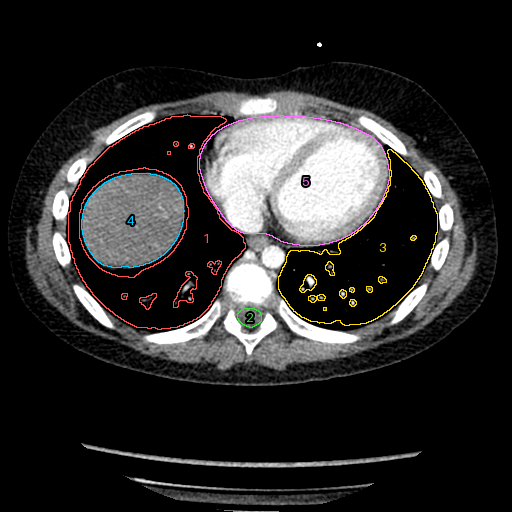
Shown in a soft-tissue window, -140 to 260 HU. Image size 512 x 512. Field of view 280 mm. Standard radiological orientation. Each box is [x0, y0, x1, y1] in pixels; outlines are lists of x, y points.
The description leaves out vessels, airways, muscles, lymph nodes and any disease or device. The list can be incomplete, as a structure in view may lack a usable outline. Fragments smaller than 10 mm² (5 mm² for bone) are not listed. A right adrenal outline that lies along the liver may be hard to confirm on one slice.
Axial CT image, boy aged 10, IV contrast given.
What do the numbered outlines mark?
1: right lung
2: vertebral canal
3: left lung
4: liver
5: heart
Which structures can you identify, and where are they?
- Right lung: outline 187,114 226,119 203,142 197,157 197,172 203,191 219,217 243,237 245,248 229,265 217,294 199,317 177,327 136,327 106,308 82,280 68,242 70,201 88,167 109,146 143,126 with a hole 144,167 169,175 181,186 188,208 186,228 174,249 162,260 133,277 118,276 100,268 83,248 79,237 81,204 92,188 109,175 with a hole 218,260 221,263 214,274 207,264 with a hole 187,271 197,278 196,287 190,290 193,300 179,300 174,307 177,293 190,277 185,274 with a hole 153,293 156,296 147,309 139,299
- Liver: outline 131,173 156,174 176,185 183,199 182,226 171,247 149,263 133,267 103,265 93,257 84,241 81,229 83,209 88,198 104,182
- Heart: outline 278,115 340,122 370,135 381,145 389,169 387,188 373,214 351,234 329,243 299,245 280,241 265,233 243,233 225,220 212,201 199,169 200,153 206,141 217,130 238,120
- Vertebral canal: [237, 308, 261, 327]
- Esophagus: [248, 236, 268, 250]
- Left lung: outline 388,149 406,162 422,180 437,213 435,242 421,275 395,305 366,323 344,325 339,320 319,323 301,317 278,289 278,276 288,252 309,250 320,254 324,249 330,254 340,252 338,243 367,223 386,195 391,175 with a hole 308,274 316,283 310,290 302,292 299,289
- Bone: [52, 191, 68, 218]; [53, 233, 70, 265]; [67, 159, 85, 182]; outline 74,286 78,286 83,289 99,305 111,323 110,327 100,322 91,314 80,301 74,290; outline 147,112 153,115 149,121 136,127 110,143 106,141 106,138 122,124 136,116; outline 216,302 219,303 221,314 219,318 201,337 196,339 191,338 184,342 162,344 150,341 147,338 148,336 153,334 169,332 183,328 197,321 205,315; outline 231,310 233,312 234,317 240,325 240,331 242,333 255,334 258,332 261,329 261,323 267,314 269,314 276,323 275,328 263,336 253,347 249,354 246,351 246,346 239,338 226,329 224,321; outline 253,264 256,264 262,268 271,282 270,293 260,303 251,301 244,302 238,300 237,298 240,298 241,296 235,291 230,291 238,286 247,277; [240, 98, 279, 114]; outline 282,300 291,312 304,322 319,328 351,334 356,338 350,342 345,343 330,343 313,340 297,333 289,326 279,312 280,302; outline 362,114 365,114 369,120 378,124 394,135 403,144 406,152 404,154 395,150 379,138 368,127 361,124 357,119; outline 424,286 426,287 425,292 420,300 406,315 400,320 393,323 392,321 404,300 412,292; [424, 171, 441, 197]; [432, 240, 448, 269]; [439, 204, 453, 229]
- Body surface (skin): outline 324,62 367,64 412,80 446,110 479,158 493,199 497,261 487,294 463,323 428,349 372,371 289,385 242,386 167,379 106,363 62,341 29,311 16,289 10,268 7,245 10,204 20,170 32,146 54,117 74,98 107,76 143,66 175,66 227,76 263,77